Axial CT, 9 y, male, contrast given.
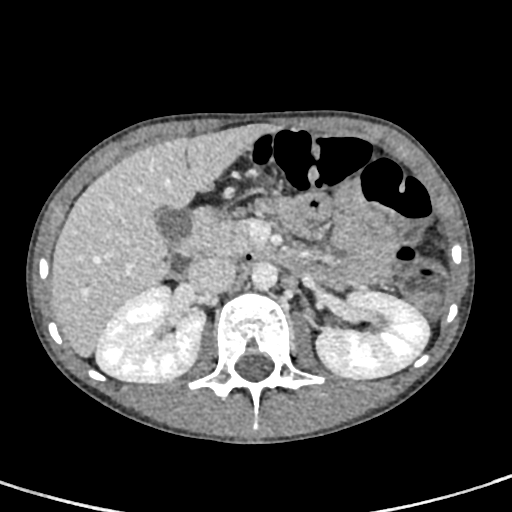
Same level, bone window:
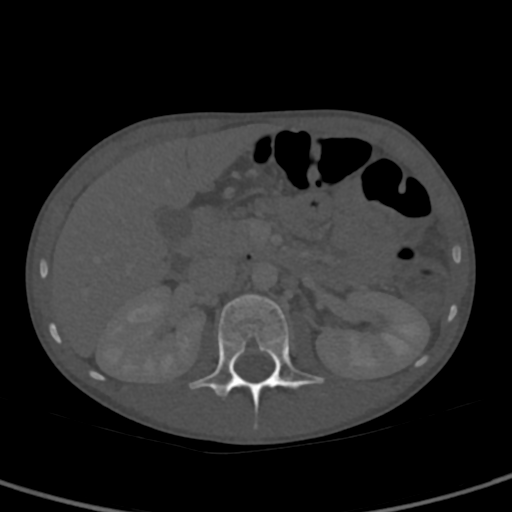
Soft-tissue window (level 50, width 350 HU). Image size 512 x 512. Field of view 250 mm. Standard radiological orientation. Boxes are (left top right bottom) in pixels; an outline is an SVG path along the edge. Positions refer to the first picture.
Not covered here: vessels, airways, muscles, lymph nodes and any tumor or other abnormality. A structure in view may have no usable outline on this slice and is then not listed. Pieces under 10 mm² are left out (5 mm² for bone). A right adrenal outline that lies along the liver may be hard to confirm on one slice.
Outlined structures:
Liver at outline M256 124H271L278 128L255 137L186 204H162L152 209L154 228L167 245L162 278L125 299L112 312L88 355L76 352L58 320L52 270L58 239L81 195L103 173L132 154L160 144Z; area 46.9 cm². The right kidney is at outline M156 286L169 288L172 295L171 308L156 330L159 340L174 330L190 312L204 315L196 358L184 373L164 383L114 377L96 360L98 339L125 303Z; area 17.0 cm². Gallbladder at (154 207 192 241); area 2.6 cm². Duodenum at (166 247 199 280); (192 204 220 224); (230 252 257 267); area 4.0 cm². The pancreas is at (180 220 258 258); area 4.7 cm². Vertebral canal at (236 353 273 382). Large bowel at outline M285 127L303 128L319 136L347 135L369 140L374 154L395 158L406 171L420 179L433 206L434 221L423 231L417 251L439 261L450 275L447 303L434 322L398 291L394 278V258L401 240L398 225L385 211L364 200L357 174L332 189L300 191L286 182L272 161L256 166L245 156L247 148L259 136Z; area 30.2 cm². Small bowel: outline M356 177L361 200L377 208L397 227L392 285L357 282L344 290H337L309 275L296 277L262 255L267 244L278 250H308L330 257L333 255L330 242L334 220L330 217L325 222L309 221L307 225L312 238L285 234L274 228L266 215L256 209V198L329 192Z; area 22.8 cm². Left kidney: outline M355 291L393 296L425 318L429 337L423 351L412 363L373 379L344 377L325 366L316 348L318 336L324 330L379 334L386 327V319L380 313L357 309L348 303L347 296Z; area 15.1 cm². Bone: (40 259 48 278); (49 323 61 343); (89 370 104 380); outline M245 294L266 297L280 307L288 327V355L292 366L301 373L323 378L321 383L296 388L264 386L259 393L257 413L254 411L252 394L245 386L233 387L225 396L217 395L208 386L194 389L189 386L216 369L220 314L228 302Z with a hole M244 351L267 352L275 364L272 373L256 383L240 377L233 368Z; (414 356 427 366); (447 304 457 321); (452 245 461 263). Body surface (skin) at outline M306 110L362 113L399 126L427 150L455 190L472 239L474 286L465 327L442 367L406 400L372 419L326 435L263 444L221 443L155 429L108 408L72 383L51 360L38 337L26 290V261L32 231L42 206L62 177L102 140L151 118L199 112Z.